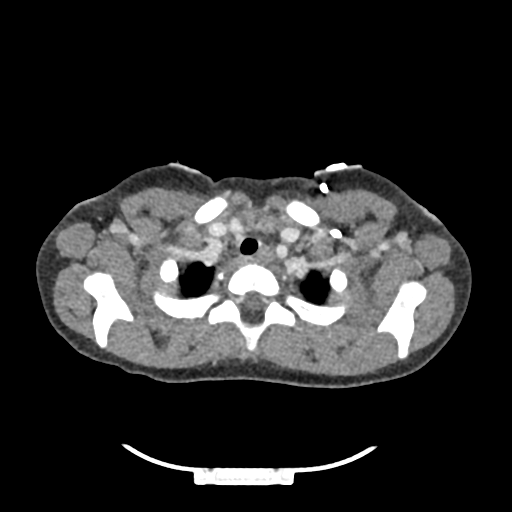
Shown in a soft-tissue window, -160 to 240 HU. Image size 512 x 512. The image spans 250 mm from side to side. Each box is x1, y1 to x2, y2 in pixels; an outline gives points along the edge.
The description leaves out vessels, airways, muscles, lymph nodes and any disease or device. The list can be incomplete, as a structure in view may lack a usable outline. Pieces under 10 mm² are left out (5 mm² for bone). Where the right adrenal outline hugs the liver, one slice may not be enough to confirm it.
Transverse CT slice, 3-year-old boy, with contrast.
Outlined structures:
| Organ or tissue | Where |
|---|---|
| Spinal canal | x1=239 y1=291 x2=265 y2=323 |
| Right lung | x1=178 y1=261 x2=214 y2=297 |
| Left lung | x1=303 y1=275 x2=326 y2=301 |
| Esophagus | x1=244 y1=245 x2=274 y2=263 |
| Bones | outline [96, 273, 107, 274, 110, 276, 117, 293, 131, 314, 131, 319, 129, 320, 119, 318, 112, 322, 107, 332, 107, 341, 104, 345, 98, 343, 93, 326, 93, 318, 97, 307, 97, 301, 84, 287, 85, 280]; outline [157, 294, 179, 300, 189, 300, 212, 295, 216, 299, 211, 305, 212, 308, 229, 300, 237, 308, 241, 323, 248, 328, 258, 327, 264, 322, 266, 310, 273, 302, 291, 312, 294, 321, 290, 325, 281, 323, 267, 325, 257, 338, 255, 345, 250, 348, 246, 337, 235, 323, 231, 321, 212, 323, 208, 318, 208, 310, 198, 317, 175, 317, 157, 305, 155, 300]; x1=160 y1=260 x2=177 y2=281; x1=195 y1=198 x2=225 y2=223; x1=228 y1=264 x2=277 y2=295; x1=287 y1=202 x2=318 y2=225; outline [290, 297, 297, 298, 315, 306, 331, 308, 341, 307, 343, 309, 343, 312, 337, 319, 326, 325, 312, 323, 299, 316, 289, 305, 288, 299]; x1=330 y1=270 x2=346 y2=291; outline [411, 282, 415, 282, 422, 286, 425, 290, 425, 296, 413, 311, 413, 332, 409, 340, 406, 354, 404, 356, 400, 356, 398, 354, 398, 343, 396, 338, 390, 332, 381, 331, 379, 326, 393, 304, 401, 287, 404, 284] |
| Skin surface | outline [162, 164, 188, 166, 215, 181, 231, 176, 310, 178, 358, 168, 380, 174, 433, 214, 463, 249, 471, 270, 471, 289, 457, 328, 424, 365, 411, 373, 379, 383, 332, 389, 253, 380, 172, 383, 87, 357, 62, 337, 46, 314, 36, 277, 38, 255, 52, 229, 77, 204, 135, 172] |